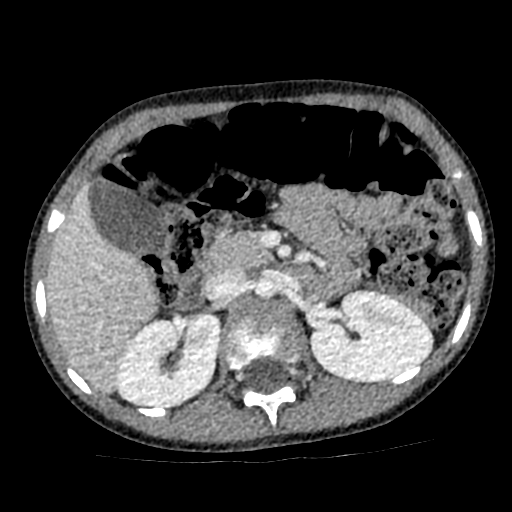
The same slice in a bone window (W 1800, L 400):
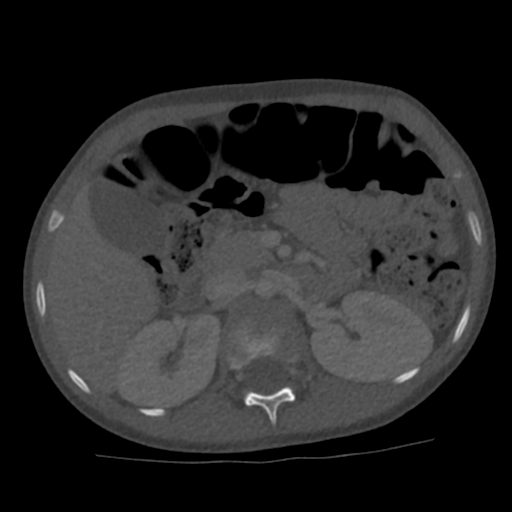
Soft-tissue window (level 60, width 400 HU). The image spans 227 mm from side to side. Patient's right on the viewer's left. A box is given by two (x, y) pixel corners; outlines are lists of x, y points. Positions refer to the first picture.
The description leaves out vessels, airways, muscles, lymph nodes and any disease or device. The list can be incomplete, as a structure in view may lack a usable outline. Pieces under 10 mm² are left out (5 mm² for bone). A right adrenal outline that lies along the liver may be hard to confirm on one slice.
CT, axial slice, 5 y, boy, with intravenous contrast.
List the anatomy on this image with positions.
Liver: outline (84, 184) (87, 217) (92, 231) (108, 246) (143, 268) (155, 297) (152, 314) (131, 335) (119, 354) (111, 392) (97, 389) (74, 368) (58, 341) (48, 304) (48, 273) (56, 238) (68, 209). The gallbladder is at outline (93, 178) (99, 178) (156, 204) (165, 220) (166, 235) (163, 244) (148, 253) (135, 255) (120, 251) (103, 240) (95, 232) (88, 211) (88, 186). Large intestine: outline (251, 100) (263, 100) (266, 109) (278, 101) (289, 105) (289, 100) (376, 108) (402, 120) (425, 141) (459, 198) (455, 227) (467, 273) (461, 302) (445, 329) (434, 330) (406, 302) (371, 286) (363, 277) (363, 258) (372, 231) (379, 221) (399, 209) (403, 197) (393, 191) (371, 194) (335, 191) (324, 184) (316, 171) (308, 182) (278, 184) (256, 177) (249, 169) (269, 197) (266, 215) (219, 229) (201, 259) (181, 282) (173, 305) (168, 309) (160, 306) (153, 282) (138, 258) (150, 255) (166, 244) (166, 215) (153, 199) (102, 177) (98, 172) (99, 166) (130, 136) (141, 132) (148, 136) (152, 129) (162, 124) (173, 124) (183, 129) (183, 123) (188, 120) (219, 114) (234, 104). Right kidney: outline (193, 314) (210, 314) (220, 325) (215, 365) (206, 385) (184, 401) (165, 408) (139, 405) (124, 398) (117, 388) (117, 371) (130, 340) (152, 322) (169, 321) (177, 335) (177, 347) (158, 364) (164, 371) (175, 370) (182, 359) (186, 321). Duodenum: (178, 263)-(212, 309). The pancreas is at (209, 232)-(270, 270). The spinal canal is at (242, 356)-(290, 393). The small intestine is at outline (314, 182) (334, 193) (370, 196) (389, 193) (402, 199) (393, 212) (378, 219) (371, 227) (362, 255) (362, 286) (344, 292) (333, 301) (309, 300) (302, 292) (299, 279) (278, 267) (278, 261) (300, 261) (324, 269) (328, 261) (268, 217) (279, 203) (278, 192) (282, 188). Left kidney at outline (355, 290) (383, 292) (411, 309) (425, 323) (433, 338) (428, 357) (417, 366) (380, 381) (356, 381) (326, 370) (312, 350) (312, 333) (325, 324) (335, 322) (342, 327) (350, 342) (359, 340) (360, 333) (342, 307) (344, 296). Bones at (36, 283)-(45, 314); (48, 211)-(63, 230); (69, 370)-(89, 391); (142, 408)-(163, 416); outline (239, 330) (246, 330) (251, 336) (255, 338) (260, 338) (265, 335) (274, 336) (276, 338) (274, 350) (269, 354) (258, 355) (245, 362) (238, 368) (233, 367) (231, 365) (231, 359) (228, 353) (233, 343) (237, 339) (236, 333); outline (284, 387) (289, 387) (292, 390) (294, 398) (291, 401) (282, 402) (278, 406) (274, 421) (270, 419) (266, 411) (261, 406) (248, 405) (244, 401) (244, 398) (248, 392) (255, 392) (258, 394) (268, 395); (394, 368)-(417, 383); (453, 308)-(469, 340); (468, 213)-(481, 243). The skin surface is at outline (306, 79) (359, 82) (402, 92) (430, 112) (469, 159) (487, 201) (494, 237) (491, 294) (471, 346) (450, 374) (412, 408) (378, 427) (342, 437) (240, 453) (187, 453) (143, 445) (104, 428) (81, 412) (54, 382) (38, 354) (28, 325) (24, 304) (26, 251) (34, 222) (50, 189) (81, 146) (105, 121) (140, 100) (191, 88).